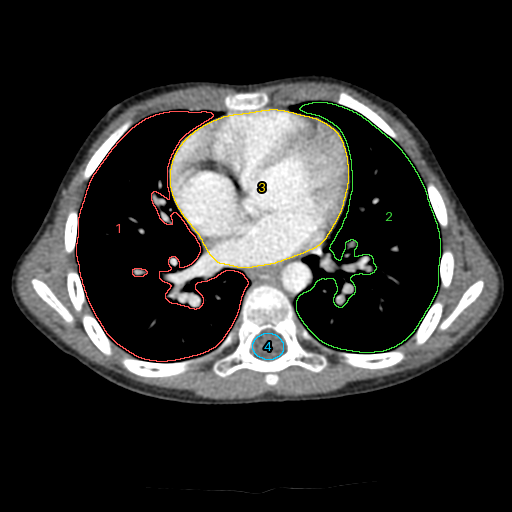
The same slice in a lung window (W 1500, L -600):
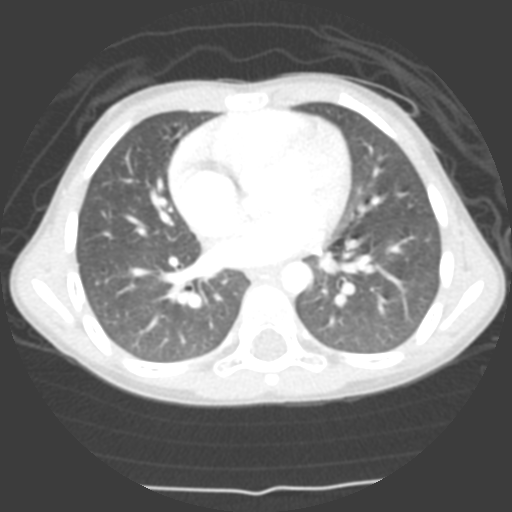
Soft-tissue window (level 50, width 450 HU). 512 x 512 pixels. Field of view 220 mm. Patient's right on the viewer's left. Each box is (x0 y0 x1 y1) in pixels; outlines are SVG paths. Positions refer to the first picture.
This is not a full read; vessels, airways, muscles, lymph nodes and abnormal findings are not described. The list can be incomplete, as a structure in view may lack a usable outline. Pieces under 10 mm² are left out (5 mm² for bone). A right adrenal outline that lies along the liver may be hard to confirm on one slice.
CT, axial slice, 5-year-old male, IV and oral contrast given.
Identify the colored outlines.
1: right lung
2: left lung
3: heart
4: spinal canal
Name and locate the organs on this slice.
[{"structure": "right lung", "location": ["outline M169 111H206L213 116L187 133L173 151L167 167L169 199L155 191L151 194L159 217L171 224L170 215L176 212L200 246V252L191 264L179 267L178 260L172 256L168 260L171 269L159 272V277L171 285L165 297L172 303L198 308L203 298L195 284L225 270L242 273L248 284L231 327L215 347L189 357L156 361L134 355L106 333L82 284L76 243L80 209L89 182L100 164L132 127L145 118Z"]},
{"structure": "heart", "location": ["outline M269 109L316 118L338 133L348 164L343 205L326 238L312 249L275 263L252 267L219 263L209 254L174 200L170 187L172 160L182 142L203 125L223 116Z"]},
{"structure": "spinal canal", "location": ["(252 333 283 359)"]},
{"structure": "esophagus", "location": ["(262 268 277 274)"]},
{"structure": "left lung", "location": ["outline M312 102H327L352 110L389 137L417 172L437 223L440 238L437 291L414 331L401 343L383 351L359 352L328 345L307 328L296 311L298 296L321 278L335 280L337 291L333 301L341 307L355 291L350 277L359 273L369 274L376 268L370 255L354 256L357 243L352 239L345 243L340 260L329 249L348 210L352 190L351 160L346 141L335 125L299 109Z"]},
{"structure": "bones", "location": ["outline M34 279L39 280L48 287L58 301L70 314L72 317L71 321H66L53 307L38 294L32 283V280Z", "(64 213 77 251)", "(67 273 83 310)", "(83 316 110 354)", "outline M126 124L128 125L124 131L110 147L95 169L90 175L86 177L84 175V172L93 155L112 134Z", "(124 359 187 377)", "outline M264 285L274 288L286 297L291 308L298 344L307 354H316L325 360V365L319 371H312L295 364L278 371L240 368L225 376L215 371L216 364L232 355L238 348L246 300L255 288Z with a hole M272 326L283 335L288 351L272 362H264L253 357L249 353V347L253 337L260 330Z", "(225 336 231 344)", "(226 92 267 110)", "(266 374 277 384)", "outline M343 93L374 112L387 124L395 135L392 136L387 133L356 109L340 103V95Z", "(345 352 402 368)", "(417 303 441 343)", "(428 186 447 225)", "(440 252 453 286)", "outline M479 281H481L483 284L481 291L476 298L466 306L447 327L442 329L440 326L457 307L465 292L472 285Z"]},
{"structure": "skin surface", "location": ["outline M301 75L336 78L375 94L398 108L425 139L501 273L499 304L469 343L436 367L402 383L374 391L299 401L197 404L151 397L117 385L60 349L31 323L14 297V269L76 154L112 108L136 94L165 85L254 83Z"]}]